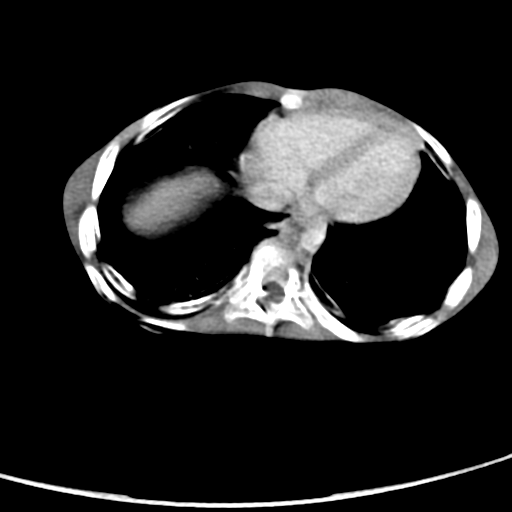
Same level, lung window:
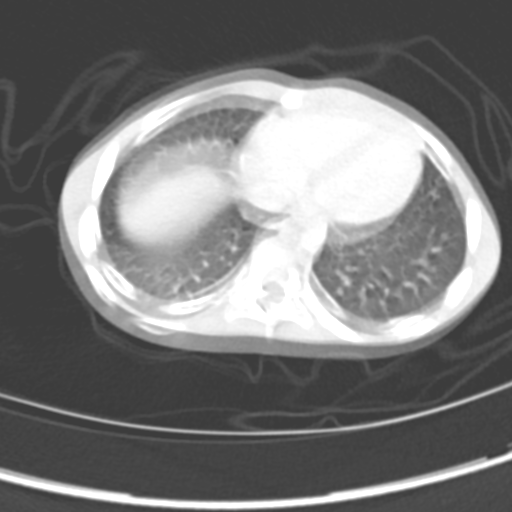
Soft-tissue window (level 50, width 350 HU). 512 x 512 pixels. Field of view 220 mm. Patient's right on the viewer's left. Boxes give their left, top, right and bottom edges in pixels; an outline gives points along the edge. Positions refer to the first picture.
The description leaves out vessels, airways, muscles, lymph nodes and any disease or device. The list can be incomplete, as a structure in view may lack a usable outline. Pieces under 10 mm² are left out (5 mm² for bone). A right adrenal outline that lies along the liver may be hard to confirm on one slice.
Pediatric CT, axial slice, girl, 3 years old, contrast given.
Anatomy:
Spinal canal at left=264, top=269, right=286, bottom=292. Right lung: outline (225, 97) (247, 98) (247, 104) (263, 114) (231, 151) (217, 139) (208, 141) (203, 138) (156, 151) (135, 174) (126, 178) (120, 189) (119, 223) (125, 235) (134, 242) (149, 247) (170, 247) (190, 236) (226, 204) (234, 201) (240, 204) (242, 216) (254, 222) (260, 231) (247, 255) (210, 285) (194, 292) (187, 291) (183, 297) (177, 295) (165, 299) (151, 295) (128, 280) (103, 248) (98, 215) (100, 198) (123, 157) (161, 132) (183, 112). The left lung is at outline (423, 156) (454, 186) (461, 199) (466, 244) (463, 265) (442, 297) (422, 311) (383, 322) (356, 318) (321, 285) (312, 270) (314, 259) (331, 234) (345, 240) (351, 234) (397, 213) (420, 179). Heart at outline (304, 109) (349, 112) (381, 124) (404, 138) (413, 148) (418, 162) (417, 175) (407, 195) (382, 215) (356, 221) (289, 207) (253, 187) (242, 168) (242, 154) (248, 140) (266, 119). Esophagus: left=293, top=211, right=307, bottom=226. The liver is at outline (197, 171) (211, 174) (216, 180) (218, 188) (182, 218) (172, 225) (152, 233) (135, 231) (127, 224) (125, 219) (127, 210) (146, 191) (170, 178). The bones are at left=79, top=207, right=99, bottom=254; outline (103, 264) (110, 265) (123, 279) (127, 280) (129, 285) (133, 288) (133, 298) (125, 295) (110, 280) (105, 279) (104, 281) (114, 297) (110, 298) (102, 290) (100, 285) (91, 279) (87, 267) (91, 266) (98, 273) (100, 273) (100, 268); outline (112, 144) (115, 144) (117, 146) (117, 152) (113, 161) (113, 165) (103, 187) (98, 195) (94, 198) (92, 196) (92, 187) (100, 158) (108, 147); outline (184, 99) (186, 99) (180, 103) (179, 102) (173, 107) (175, 110) (173, 115) (170, 115) (166, 119) (149, 129) (142, 126) (144, 119) (148, 115) (157, 112) (178, 101) (182, 101); left=147, top=319, right=184, bottom=328; outline (263, 245) (273, 246) (284, 257) (281, 265) (273, 267) (262, 277) (261, 289) (265, 294) (255, 299) (255, 303) (266, 314) (272, 309) (272, 304) (283, 301) (284, 286) (291, 268) (297, 273) (297, 290) (302, 292) (307, 283) (320, 305) (359, 339) (342, 338) (323, 326) (300, 295) (297, 298) (311, 323) (304, 327) (291, 319) (279, 318) (271, 326) (270, 332) (266, 331) (263, 322) (245, 315) (228, 320) (225, 312) (231, 302) (225, 298) (215, 306) (206, 304) (199, 311) (169, 313) (162, 309) (171, 304) (198, 300) (217, 291) (244, 267) (249, 268) (255, 253); left=282, top=91, right=300, bottom=107; left=393, top=316, right=435, bottom=336; outline (416, 127) (419, 127) (426, 134) (429, 135) (446, 152) (449, 160) (448, 163) (444, 161) (433, 147) (422, 137); left=445, top=268, right=471, bottom=306; left=467, top=200, right=481, bottom=250. Skin surface at outline (252, 82) (352, 90) (397, 110) (429, 132) (457, 165) (489, 216) (496, 234) (496, 264) (475, 299) (448, 321) (410, 339) (314, 343) (245, 335) (155, 333) (103, 298) (84, 270) (64, 222) (64, 191) (75, 168) (119, 128) (166, 100) (181, 95) (220, 92).